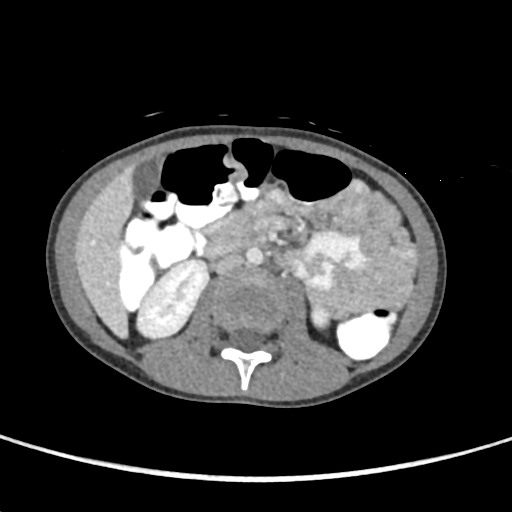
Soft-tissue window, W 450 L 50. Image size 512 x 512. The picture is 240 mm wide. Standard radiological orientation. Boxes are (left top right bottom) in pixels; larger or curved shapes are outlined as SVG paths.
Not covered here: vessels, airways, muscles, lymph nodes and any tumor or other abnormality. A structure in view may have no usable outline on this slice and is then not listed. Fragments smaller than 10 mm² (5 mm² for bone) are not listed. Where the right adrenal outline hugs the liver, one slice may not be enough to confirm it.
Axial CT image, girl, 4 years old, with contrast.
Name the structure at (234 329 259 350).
Spinal canal.
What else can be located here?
- Liver: outline M132 164V206L119 233L117 252V293L126 313L128 328L127 338L122 339L101 319L82 285L76 268L75 243L78 227L89 206L122 170Z
- Gallbladder: (132 159 158 199)
- Duodenum: outline M228 240H249L262 244L263 246L243 247L221 257L215 259H208L206 256L205 249L209 244Z
- Small intestine: (137 187 175 222); outline M355 180H361L395 205L401 217L400 224L416 246L415 282L400 309L384 305L343 318H332L329 308L323 305L311 307L300 281L272 260L274 253L300 248L308 241L310 225L297 214L288 228L265 230L253 236L211 241L204 231L238 211L245 203L258 200L269 183L278 186L292 202L312 205L338 196Z
- Large intestine: outline M243 136H257L287 148L337 156L350 166L353 179L336 195L314 203L296 202L278 183L266 181L259 197L240 201L234 210L204 226L201 231L207 242L203 254L182 259L165 269L149 287L138 307L129 311L121 298L119 279L124 230L129 221L140 214L161 224L176 217L177 196L160 186L162 159L179 148Z; (337 308 397 360)
- Right kidney: outline M189 260L204 262L209 268V279L188 318L171 335L161 338L146 337L136 326V316L146 296L170 269Z
- Left kidney: (311 307 329 329)
- Bones: outline M226 348H233L244 353L264 351L270 354L271 358L266 362H259L253 368L249 376L247 388L244 390L241 387L242 379L236 363L230 359H225L221 355L222 351Z
- Skin surface: outline M208 125L247 129L289 127L322 134L377 158L417 190L432 212L443 239L445 288L430 331L403 363L379 379L337 399L307 407L269 408L192 401L160 393L102 362L73 338L52 301L45 262L48 230L60 199L81 174L106 156L162 132Z